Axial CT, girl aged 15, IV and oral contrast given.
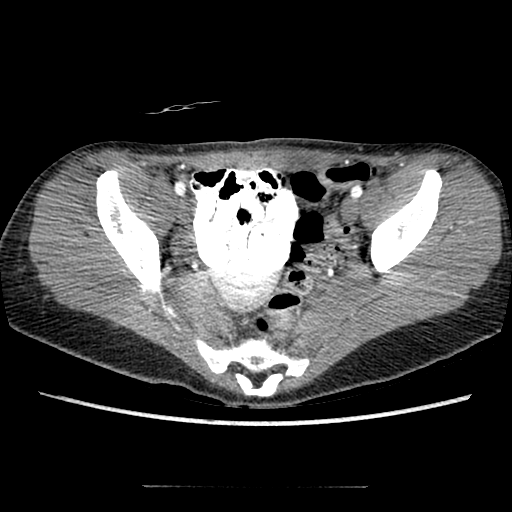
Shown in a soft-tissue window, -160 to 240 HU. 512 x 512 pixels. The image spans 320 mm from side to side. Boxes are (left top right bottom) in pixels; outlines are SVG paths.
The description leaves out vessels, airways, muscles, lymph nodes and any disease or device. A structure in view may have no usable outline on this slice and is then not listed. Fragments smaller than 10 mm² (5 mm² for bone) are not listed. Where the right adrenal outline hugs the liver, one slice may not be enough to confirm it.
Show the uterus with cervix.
Outline M185 224H188L191 229L195 255L203 264L213 270H269L281 266L279 275L269 294L258 308L250 312H243L228 307L218 293L212 276L205 268L194 261L175 262L171 259L170 238L176 229Z.
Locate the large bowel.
Outline M364 159L373 166H387L388 169L381 175L341 190L331 198L337 221L362 232L356 247L358 256L346 265H328L319 273L289 340L280 345L275 340L272 319L263 310L288 261L295 226L301 216L288 176L303 170L355 164Z.
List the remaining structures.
Small bowel: outline M220 167L241 170L274 168L284 174L299 212L293 225L287 258L282 264L267 268L219 269L200 258L193 223L197 193L186 176L201 169Z
Rectum: (252 314 272 337)
Bone: outline M109 170L117 173L119 191L128 207L157 239L160 279L159 285L153 289L145 286L131 271L100 223L96 204V183L99 177Z; outline M199 340L214 350H229L237 348L250 340H262L273 351L292 360H306L307 365L300 375H289L286 372L288 367L285 363H276L268 367L252 369L239 361H231L222 372L217 373L210 368L200 354L197 345Z; outline M238 374L247 378L254 389L260 388L265 381L273 374H279L281 375V378L275 390L271 394L257 395L247 394L242 389L236 377Z; outline M428 170H434L441 179L437 211L431 226L421 241L402 260L387 271H379L372 261V234L382 222L411 201Z
Body surface (skin): outline M262 138H316L369 144L436 142L459 148L479 160L497 178L510 214V297L497 331L453 357L403 377L295 407L260 411L227 407L179 387L147 383L121 375L36 341L14 328L1 297V230L28 188L50 165L64 155L96 142L188 144Z